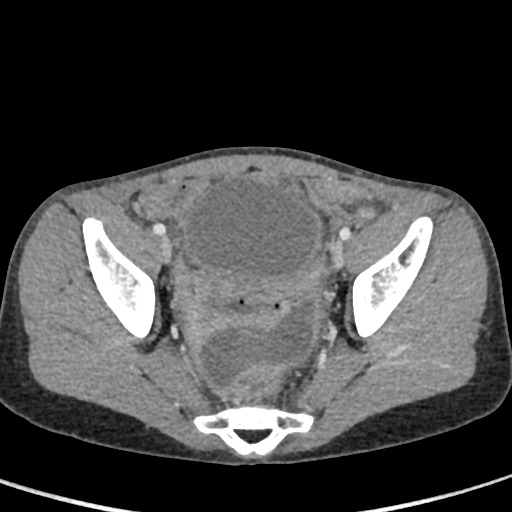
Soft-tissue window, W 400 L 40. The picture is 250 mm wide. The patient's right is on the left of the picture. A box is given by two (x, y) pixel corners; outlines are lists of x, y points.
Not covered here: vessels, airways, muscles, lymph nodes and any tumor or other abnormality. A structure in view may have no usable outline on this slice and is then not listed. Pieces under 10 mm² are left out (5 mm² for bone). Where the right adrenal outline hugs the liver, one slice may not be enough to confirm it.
Transverse CT slice, male aged 9, with contrast.
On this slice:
Large bowel: (140, 183)-(171, 215); outline (315, 288) (319, 292) (319, 331) (309, 356) (288, 372) (274, 363) (247, 365) (234, 378) (229, 393) (218, 396) (196, 369) (188, 342) (225, 325) (269, 330) (294, 301); (313, 180)-(367, 204)
Small bowel: outline (190, 177) (203, 177) (209, 182) (191, 204) (182, 232) (185, 251) (201, 271) (221, 279) (242, 278) (282, 284) (309, 269) (320, 254) (327, 255) (321, 279) (297, 295) (271, 326) (225, 322) (188, 339) (182, 333) (176, 320) (178, 295) (173, 278) (174, 251) (167, 218) (175, 194) (174, 185)
Bladder: outline (242, 175) (262, 176) (283, 185) (305, 201) (321, 220) (321, 236) (312, 261) (288, 279) (267, 282) (215, 275) (199, 266) (188, 252) (185, 226) (195, 203) (213, 186)
Rectum: (232, 365)-(282, 402)
Bone: outline (87, 218) (99, 220) (105, 234) (117, 250) (152, 281) (154, 312) (150, 328) (143, 337) (134, 335) (124, 326) (97, 288) (90, 269) (83, 234) (83, 224); outline (242, 407) (273, 409) (289, 414) (305, 414) (312, 418) (312, 422) (307, 431) (293, 431) (286, 434) (272, 449) (264, 454) (255, 451) (242, 454) (228, 445) (216, 433) (204, 433) (194, 423) (194, 420) (199, 416) (215, 416) (229, 409) with a hole (265, 427) (270, 427) (272, 432) (267, 438) (256, 444) (247, 444) (232, 431) (234, 428); outline (422, 217) (429, 218) (432, 229) (425, 256) (416, 276) (383, 323) (371, 334) (360, 335) (355, 323) (352, 298) (356, 278) (392, 251) (404, 238) (410, 226)
Body surface (skin): outline (237, 146) (302, 150) (386, 176) (441, 186) (466, 200) (483, 222) (499, 265) (510, 316) (510, 397) (475, 421) (418, 441) (306, 464) (241, 467) (221, 467) (103, 447) (47, 431) (1, 407) (1, 279) (16, 240) (35, 209) (51, 194) (71, 184) (205, 150)